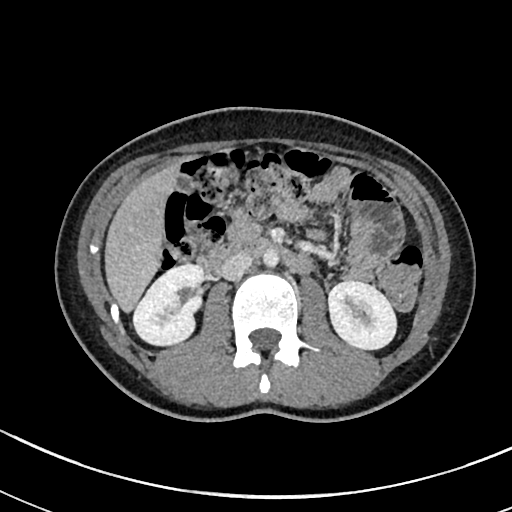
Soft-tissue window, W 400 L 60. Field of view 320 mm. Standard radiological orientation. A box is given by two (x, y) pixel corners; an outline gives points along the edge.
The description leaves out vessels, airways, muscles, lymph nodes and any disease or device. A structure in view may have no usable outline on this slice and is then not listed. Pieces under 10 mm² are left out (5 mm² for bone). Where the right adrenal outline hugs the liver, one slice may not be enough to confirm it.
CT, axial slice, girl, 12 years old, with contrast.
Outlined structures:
- Vertebral canal: (251, 328)-(279, 349)
- Liver: outline (176, 163) (179, 165) (161, 213) (155, 271) (132, 309) (126, 313) (113, 298) (106, 279) (104, 250) (108, 228) (120, 204) (137, 185)
- Gallbladder: (174, 174)-(193, 193)
- Duodenum: outline (261, 237) (267, 237) (272, 242) (292, 250) (295, 252) (295, 255) (288, 261) (284, 261) (274, 249) (268, 247) (263, 251) (259, 257) (255, 257) (248, 253) (235, 253) (220, 267) (216, 269) (210, 266) (210, 260) (213, 254) (222, 245) (232, 243) (239, 246) (244, 246)
- Small bowel: (227, 205)-(263, 244); outline (289, 148) (315, 152) (358, 172) (367, 172) (396, 199) (405, 223) (404, 242) (395, 254) (376, 266) (373, 283) (342, 278) (350, 217) (339, 206) (320, 207) (303, 225) (287, 225) (276, 219) (275, 211) (283, 201) (304, 203) (312, 189) (312, 182) (284, 161) (282, 154); (287, 252)-(317, 276)
- Large bowel: outline (233, 148) (242, 148) (250, 157) (260, 156) (268, 150) (277, 153) (289, 170) (310, 182) (307, 198) (300, 202) (286, 198) (267, 217) (256, 219) (244, 202) (246, 187) (239, 183) (225, 194) (219, 204) (217, 210) (228, 221) (228, 226) (208, 259) (203, 263) (179, 263) (160, 271) (158, 264) (166, 198) (172, 189) (183, 194) (195, 191) (193, 179) (178, 168) (185, 160); (375, 243)-(423, 313)
- Right kidney: outline (184, 264) (198, 265) (205, 273) (200, 284) (178, 290) (182, 304) (195, 295) (200, 295) (203, 300) (201, 306) (193, 313) (195, 320) (193, 332) (188, 338) (173, 345) (158, 346) (147, 343) (137, 334) (132, 314) (149, 287) (161, 275)
- Left kidney: outline (348, 280) (371, 285) (390, 302) (396, 316) (397, 328) (393, 338) (385, 346) (375, 349) (355, 347) (343, 340) (335, 330) (329, 314) (328, 293) (338, 282)
- Bone: (111, 304)-(118, 321); outline (260, 274) (278, 276) (294, 291) (297, 302) (296, 335) (301, 342) (309, 346) (302, 345) (298, 348) (299, 360) (296, 366) (285, 364) (274, 357) (280, 349) (278, 343) (282, 335) (272, 327) (259, 327) (248, 334) (252, 344) (251, 350) (259, 355) (258, 364) (249, 363) (243, 367) (233, 364) (237, 350) (232, 316) (234, 299) (238, 289) (248, 278); (259, 374)-(270, 393)
- Body surface (skin): outline (230, 106) (310, 110) (366, 126) (419, 157) (441, 179) (457, 203) (469, 230) (475, 258) (475, 291) (467, 322) (453, 348) (436, 369) (389, 405) (358, 417) (326, 423) (299, 421) (267, 413) (211, 422) (179, 419) (151, 409) (122, 391) (99, 369) (72, 333) (58, 300) (54, 258) (62, 220) (80, 184) (108, 155) (137, 136) (185, 116)